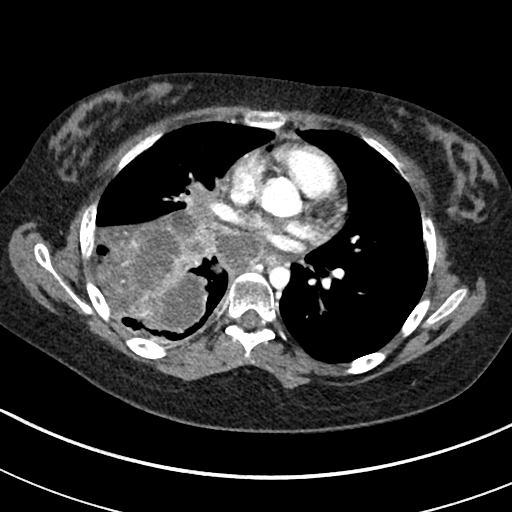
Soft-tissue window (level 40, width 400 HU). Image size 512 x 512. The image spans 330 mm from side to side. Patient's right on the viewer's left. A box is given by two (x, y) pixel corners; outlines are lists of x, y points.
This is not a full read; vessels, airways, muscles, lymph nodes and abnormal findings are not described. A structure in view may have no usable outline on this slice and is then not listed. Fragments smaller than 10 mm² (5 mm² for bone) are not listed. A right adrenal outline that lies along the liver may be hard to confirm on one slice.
CT, axial slice, female, 11 years old, with contrast.
Outlined structures:
Right breast: outline (162, 75) (206, 78) (215, 85) (216, 94) (206, 103) (155, 121) (124, 139) (83, 186) (74, 191) (62, 189) (47, 178) (41, 164) (43, 142) (50, 127) (65, 111) (107, 88). Right lung: outline (208, 122) (258, 128) (270, 132) (272, 137) (240, 155) (221, 176) (215, 175) (210, 188) (189, 171) (181, 191) (161, 198) (163, 202) (176, 205) (171, 211) (131, 223) (99, 225) (96, 222) (102, 196) (130, 164) (172, 132); outline (205, 261) (208, 262) (208, 268) (213, 274) (219, 276) (224, 273) (227, 277) (227, 284) (225, 286) (225, 290) (220, 299) (209, 313) (207, 313) (206, 311) (206, 304) (208, 301) (208, 297) (210, 295) (210, 292) (208, 290) (209, 280) (205, 274) (201, 274) (198, 272) (198, 269). The heart is at outline (290, 138) (303, 140) (326, 154) (339, 170) (347, 191) (347, 209) (336, 231) (318, 246) (300, 253) (278, 249) (236, 225) (221, 212) (218, 201) (224, 176) (238, 160) (271, 142). The spinal canal is at (242, 311)-(259, 328). Esophagus: (267, 254)-(281, 265). Left lung: outline (307, 130) (336, 130) (363, 141) (406, 182) (417, 203) (421, 220) (426, 280) (418, 301) (389, 341) (379, 349) (350, 361) (332, 363) (310, 355) (289, 332) (280, 313) (280, 299) (290, 281) (292, 265) (312, 270) (306, 256) (329, 242) (344, 226) (350, 212) (347, 183) (340, 168) (324, 150) (302, 137) (301, 134) with a hole (335, 267) (341, 267) (345, 274) (340, 280) (334, 279) (330, 288) (324, 290) (319, 279) with a hole (310, 277) (318, 280) (313, 286) (307, 283). The left breast is at outline (383, 101) (403, 102) (428, 110) (462, 130) (490, 152) (499, 164) (507, 185) (506, 207) (496, 224) (470, 235) (458, 234) (447, 225) (423, 166) (399, 142) (370, 121) (370, 112). Bones at outline (39, 243) (46, 248) (49, 255) (50, 264) (57, 276) (80, 301) (86, 304) (91, 309) (91, 312) (85, 312) (70, 295) (66, 288) (59, 282) (58, 279) (36, 259) (34, 248); (80, 207)-(95, 255); outline (88, 284) (94, 286) (103, 296) (109, 312) (107, 319) (103, 318) (94, 307) (88, 293); outline (156, 135) (159, 136) (150, 145) (142, 149) (122, 167) (119, 166) (121, 160) (126, 154) (146, 139); (127, 338)-(164, 358); outline (229, 326) (236, 326) (244, 333) (254, 334) (264, 329) (267, 329) (272, 331) (274, 336) (271, 339) (257, 343) (246, 355) (246, 350) (240, 341) (237, 339) (235, 340) (231, 335) (226, 333) (225, 330); (228, 272)-(275, 321); (246, 110)-(286, 128); (278, 330)-(285, 338); outline (374, 353) (380, 353) (383, 355) (384, 357) (379, 363) (370, 369) (359, 373) (353, 373) (349, 371) (355, 360); outline (364, 138) (374, 140) (386, 149) (399, 164) (403, 175) (390, 160) (372, 145) (364, 141); outline (424, 301) (427, 301) (429, 303) (425, 313) (415, 328) (408, 334) (405, 334) (403, 326) (406, 320) (412, 311) (420, 303); outline (427, 220) (431, 222) (435, 236) (436, 257) (431, 271) (429, 270) (429, 253) (427, 243) (424, 238) (423, 227) (423, 221); outline (458, 290) (465, 292) (456, 306) (449, 313) (443, 315) (441, 319) (429, 323) (427, 321) (428, 319) (442, 306) (452, 294). The skin surface is at outline (169, 72) (244, 74) (372, 90) (413, 102) (448, 118) (489, 149) (510, 178) (511, 185) (511, 334) (484, 371) (465, 390) (423, 413) (366, 427) (289, 435) (211, 431) (136, 409) (1, 327) (1, 187) (16, 173) (43, 130) (72, 103) (119, 82).